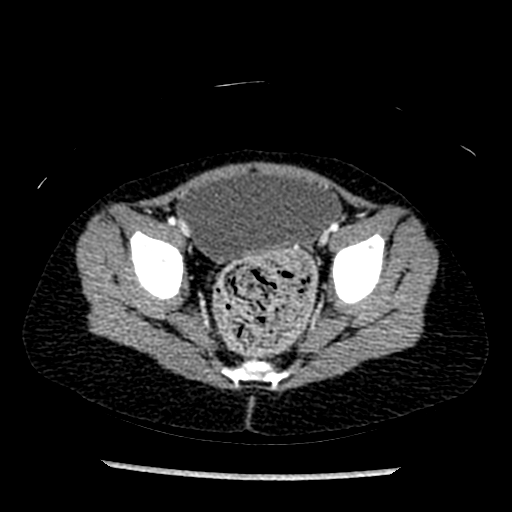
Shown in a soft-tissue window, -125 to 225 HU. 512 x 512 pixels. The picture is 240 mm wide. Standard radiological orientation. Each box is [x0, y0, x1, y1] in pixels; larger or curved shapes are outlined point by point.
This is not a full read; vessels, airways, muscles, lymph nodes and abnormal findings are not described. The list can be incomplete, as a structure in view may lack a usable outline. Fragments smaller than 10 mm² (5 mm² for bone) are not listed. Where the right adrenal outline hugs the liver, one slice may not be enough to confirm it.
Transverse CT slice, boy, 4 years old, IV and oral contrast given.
Anatomy:
| Label | Position |
|---|---|
| Urinary bladder | outline 250,173 286,176 323,185 337,196 342,216 328,224 309,246 298,241 290,242 219,262 193,239 189,225 176,214 178,206 184,196 204,184 |
| Rectum | outline 282,248 304,250 315,263 315,297 305,330 292,345 272,356 256,358 233,351 223,342 214,320 212,295 216,280 234,262 |
| Bones | outline 137,231 173,246 180,254 182,275 178,291 173,296 159,298 150,293 140,283 132,260 130,243 131,238; outline 253,361 263,362 267,364 271,372 276,374 281,374 285,372 287,373 287,375 282,377 276,383 275,386 273,386 272,382 268,380 259,381 255,379 239,379 236,383 222,371 224,369 233,371 242,368 248,362; outline 376,234 383,240 382,261 378,280 372,290 364,297 353,303 345,302 336,292 333,279 334,260 342,249 367,240 |
| Skin surface | outline 242,149 303,152 343,160 398,191 423,214 469,278 485,321 488,338 486,360 479,376 465,392 438,405 372,425 296,437 264,437 203,433 131,418 80,397 51,382 34,368 23,344 24,318 44,266 69,225 98,199 126,182 203,156 |